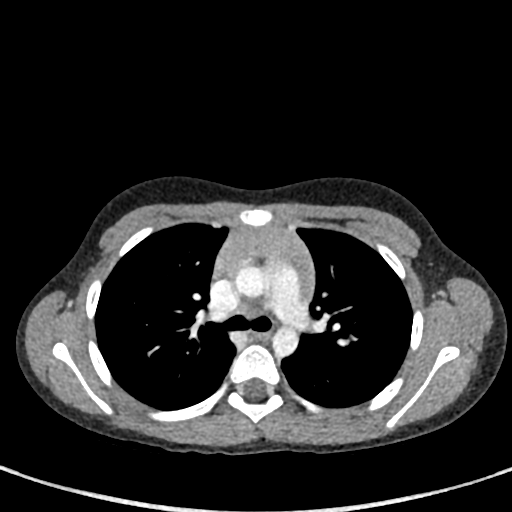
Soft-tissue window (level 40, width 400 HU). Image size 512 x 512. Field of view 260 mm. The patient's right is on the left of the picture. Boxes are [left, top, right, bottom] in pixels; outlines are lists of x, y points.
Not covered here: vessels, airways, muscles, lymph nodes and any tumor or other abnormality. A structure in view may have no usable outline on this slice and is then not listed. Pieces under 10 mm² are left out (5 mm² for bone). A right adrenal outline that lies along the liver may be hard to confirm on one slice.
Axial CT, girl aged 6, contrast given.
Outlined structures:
| Structure | Location |
|---|---|
| Spinal canal | [243, 378, 267, 401] |
| Right lung | outline 183,224 203,224 226,230 213,260 208,300 194,314 187,338 196,339 199,328 209,322 222,324 235,316 248,322 259,319 261,326 226,332 235,353 220,384 210,395 185,407 160,409 133,396 114,378 98,344 96,310 105,282 127,253 149,236 |
| Left lung | outline 303,230 344,234 364,244 393,271 409,303 409,342 399,366 372,397 358,403 336,406 312,401 290,384 282,368 282,363 298,350 303,337 339,332 342,324 331,320 354,307 350,304 329,311 314,303 316,264 300,234 with a hole 328,260 334,265 335,283 329,275 with a hole 349,331 364,337 355,344 340,348 335,339 |
| Thymus | outline 270,225 283,226 292,230 307,248 314,271 313,292 307,303 300,294 299,275 295,266 287,259 276,255 246,256 239,261 239,268 234,276 222,275 213,278 216,258 232,228 |
| Esophagus | [253, 334, 270, 342] |
| Skeleton | outline 57,343 62,343 67,348 72,361 81,374 87,386 96,396 109,407 111,410 110,413 104,411 88,394 75,372 63,360 56,357 53,354 53,347; [86, 281, 100, 317]; outline 90,342 92,342 96,346 109,372 110,379 108,385 100,378 93,366 89,353; outline 145,228 147,229 142,234 139,240 121,255 120,250 123,245 133,235; outline 224,386 225,387 221,395 213,405 202,414 191,418 171,421 157,419 152,415 161,412 182,410 198,404 215,394; outline 234,392 246,404 249,405 264,405 273,395 278,395 281,398 282,403 255,422 248,415 230,404 228,398; [231, 345, 278, 384]; [240, 210, 271, 225]; [299, 398, 316, 411]; outline 397,379 401,379 402,382 396,394 382,406 375,409 370,409 373,399 387,386; [378, 245, 404, 277]; outline 447,346 456,347 459,350 458,355 455,358 443,363 433,373 427,385 414,402 398,418 396,422 391,427 389,427 387,425 388,421 415,395 423,385 432,370 438,354 443,348; [411, 312, 422, 349] |
| Outer skin contour | outline 167,176 195,177 242,188 270,188 316,178 349,177 375,182 399,193 420,211 453,251 483,276 497,296 509,324 510,338 493,381 472,407 446,426 408,443 347,455 287,451 246,455 175,454 106,437 65,418 39,397 20,367 16,352 20,319 37,292 70,259 95,217 112,198 136,184 |